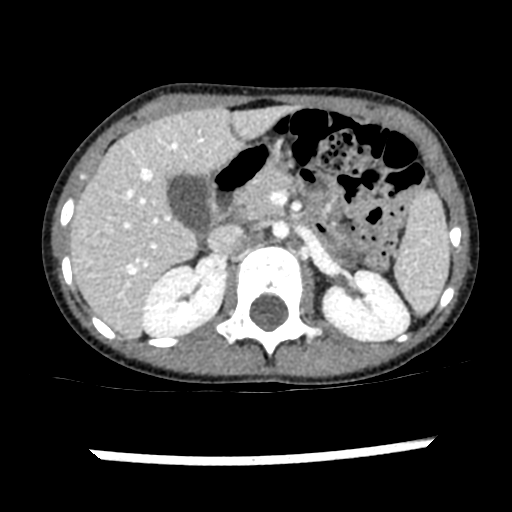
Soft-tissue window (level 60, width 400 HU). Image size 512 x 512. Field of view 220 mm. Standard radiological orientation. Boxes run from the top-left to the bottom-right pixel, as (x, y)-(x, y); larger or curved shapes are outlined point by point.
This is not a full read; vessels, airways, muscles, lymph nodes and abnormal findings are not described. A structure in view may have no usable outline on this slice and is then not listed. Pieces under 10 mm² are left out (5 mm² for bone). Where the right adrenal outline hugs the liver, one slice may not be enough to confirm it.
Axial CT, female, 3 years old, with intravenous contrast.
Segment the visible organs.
| Structure | Location |
|---|---|
| Spinal canal | outline (265, 295) (273, 295) (278, 297) (282, 300) (286, 308) (286, 315) (283, 322) (272, 329) (262, 329) (254, 323) (251, 317) (251, 307) (253, 302) (257, 298) |
| Liver | outline (284, 105) (299, 106) (248, 140) (217, 167) (206, 171) (176, 171) (166, 178) (163, 195) (167, 210) (175, 222) (195, 235) (196, 253) (169, 267) (153, 282) (143, 304) (142, 331) (138, 337) (128, 337) (110, 326) (82, 294) (71, 257) (76, 207) (110, 148) (130, 132) (182, 112) (203, 109) (245, 111) |
| Gallbladder | outline (183, 172) (203, 174) (207, 178) (211, 200) (211, 220) (209, 228) (203, 233) (194, 232) (178, 223) (170, 212) (166, 201) (165, 187) (167, 180) (173, 174) |
| Spleen | outline (421, 190) (433, 191) (440, 200) (449, 250) (448, 270) (442, 290) (432, 307) (423, 315) (419, 315) (412, 307) (395, 276) (395, 263) (406, 232) (412, 202) |
| Pancreas | outline (271, 168) (284, 172) (291, 179) (291, 182) (287, 187) (274, 189) (269, 194) (269, 200) (271, 203) (280, 206) (281, 209) (270, 214) (247, 213) (241, 211) (236, 205) (239, 193) (265, 170) |
| Duodenum | outline (263, 141) (267, 142) (272, 150) (268, 163) (260, 173) (238, 191) (233, 208) (228, 216) (217, 222) (214, 218) (212, 197) (212, 180) (214, 176) (237, 151) (250, 144) |
| Small intestine | outline (417, 161) (425, 167) (428, 180) (413, 194) (401, 227) (388, 221) (367, 224) (349, 217) (339, 221) (353, 251) (353, 267) (335, 260) (315, 233) (301, 222) (306, 200) (296, 186) (299, 169) (356, 177) (366, 168) (398, 171) |
| Large intestine | outline (310, 107) (357, 116) (398, 130) (415, 143) (420, 158) (395, 169) (366, 166) (357, 175) (299, 165) (292, 156) (290, 140) (273, 132) (272, 127) (285, 115); outline (349, 222) (371, 227) (386, 223) (390, 224) (395, 229) (395, 244) (389, 259) (389, 265) (385, 271) (378, 271) (356, 261) (354, 248) (346, 233) (346, 227) |
| Right kidney | outline (180, 266) (189, 266) (197, 275) (213, 268) (225, 271) (225, 287) (219, 306) (211, 317) (189, 332) (166, 337) (149, 335) (143, 327) (143, 313) (148, 294) (165, 273) |
| Left kidney | outline (360, 270) (380, 276) (402, 300) (409, 313) (409, 322) (401, 333) (380, 341) (361, 340) (340, 330) (326, 316) (323, 302) (326, 292) (331, 287) (338, 286) (344, 289) (351, 298) (363, 297) (355, 281) (356, 273) |
| Bones | (60, 199)-(74, 225); (62, 257)-(72, 284); (92, 317)-(114, 338); (149, 337)-(176, 347); outline (261, 247) (282, 248) (295, 257) (302, 285) (299, 318) (305, 325) (320, 330) (320, 333) (311, 337) (304, 332) (294, 339) (282, 340) (271, 353) (255, 338) (236, 338) (229, 342) (216, 328) (228, 320) (236, 308) (240, 264) (249, 251) with a hole (263, 292) (278, 295) (285, 302) (289, 313) (280, 326) (269, 332) (259, 328) (249, 317) (250, 304); (440, 288)-(453, 306); (449, 227)-(460, 246) |
| Skin surface | outline (188, 82) (370, 90) (404, 102) (435, 127) (451, 150) (469, 188) (479, 242) (477, 269) (468, 299) (456, 321) (439, 341) (387, 373) (346, 386) (313, 387) (165, 380) (109, 359) (77, 334) (53, 297) (42, 258) (43, 220) (54, 184) (78, 146) (115, 110) (153, 88) |